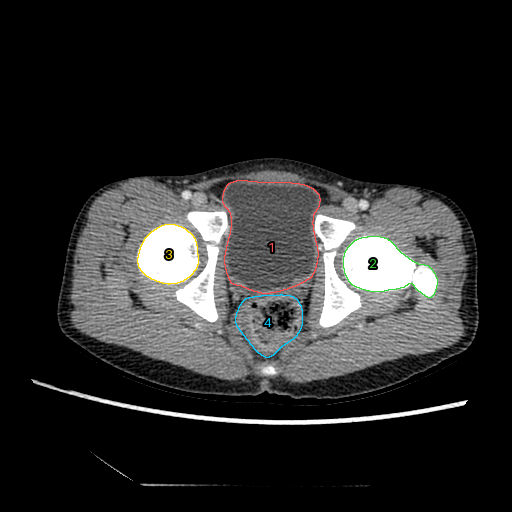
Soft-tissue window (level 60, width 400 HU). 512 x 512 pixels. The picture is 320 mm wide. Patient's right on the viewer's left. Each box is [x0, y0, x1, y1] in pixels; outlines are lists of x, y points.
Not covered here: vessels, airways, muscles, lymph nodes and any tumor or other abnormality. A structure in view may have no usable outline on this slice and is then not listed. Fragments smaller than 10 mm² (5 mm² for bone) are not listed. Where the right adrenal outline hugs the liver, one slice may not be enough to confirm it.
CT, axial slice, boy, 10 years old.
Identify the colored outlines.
1: urinary bladder
2: left femoral head
3: right femoral head
4: rectum
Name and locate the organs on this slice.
[{"structure": "right femoral head", "location": ["outline 164,224 175,224 185,228 193,235 197,245 198,264 196,269 189,277 177,283 168,284 151,279 140,270 137,263 139,249 144,238 151,231"]},
{"structure": "urinary bladder", "location": ["outline 236,180 299,183 319,194 319,206 312,222 318,257 310,278 270,293 253,291 230,282 224,255 231,217 222,202 222,195 226,185"]},
{"structure": "rectum", "location": ["outline 280,294 290,295 298,300 302,309 302,325 293,339 273,355 265,357 253,348 239,330 235,323 235,316 239,305 245,298"]},
{"structure": "left femoral head", "location": ["outline 367,236 387,238 413,261 428,265 437,278 434,294 427,297 411,283 384,291 369,291 352,285 344,273 344,252 354,240"]},
{"structure": "other bones", "location": ["outline 208,244 212,244 218,248 213,282 214,304 218,316 211,322 198,315 190,307 179,301 175,294 177,290 189,283 203,271 208,259 206,249", "outline 194,211 225,212 227,217 227,227 217,243 212,240 205,240 187,218 187,215 190,212", "[263, 366, 275, 373]", "outline 319,214 352,222 355,227 349,232 344,240 337,247 326,249 323,245 324,243 315,232 315,219 316,216", "outline 333,251 336,253 333,263 338,277 349,289 360,297 361,306 350,312 336,324 324,327 319,323 325,293 323,255 326,252"]},
{"structure": "skin surface", "location": ["outline 258,158 296,160 366,182 418,186 450,199 467,219 477,253 478,322 467,348 401,383 354,397 332,400 291,399 277,395 227,397 187,393 144,381 104,363 64,334 58,321 57,305 66,251 76,218 95,192 126,178 179,176"]}]